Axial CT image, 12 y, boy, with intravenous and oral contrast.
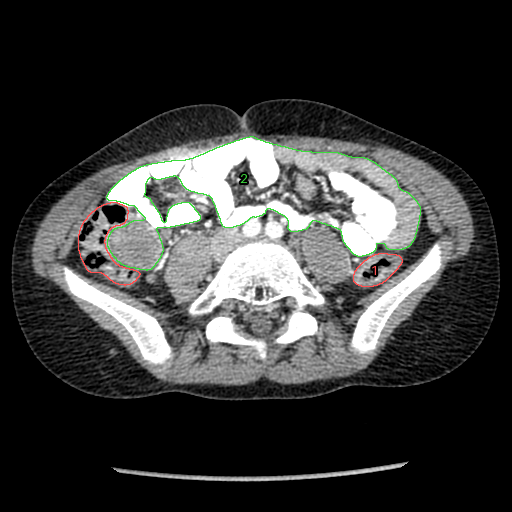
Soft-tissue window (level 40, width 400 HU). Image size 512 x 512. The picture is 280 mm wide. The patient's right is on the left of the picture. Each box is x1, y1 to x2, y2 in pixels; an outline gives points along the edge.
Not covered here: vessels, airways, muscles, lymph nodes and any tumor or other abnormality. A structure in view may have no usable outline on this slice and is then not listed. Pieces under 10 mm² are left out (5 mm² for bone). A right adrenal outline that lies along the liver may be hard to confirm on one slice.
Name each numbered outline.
1: large intestine
2: small intestine
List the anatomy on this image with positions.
- Large intestine: outline [110, 202, 122, 204, 128, 210, 125, 222, 112, 227, 108, 231, 104, 242, 107, 251, 117, 264, 140, 273, 136, 280, 130, 284, 118, 284, 100, 272, 88, 271, 78, 250, 78, 234, 83, 221, 97, 207]; outline [378, 253, 399, 255, 402, 259, 402, 262, 398, 268, 382, 283, 373, 286, 361, 286, 356, 284, 353, 281, 353, 274, 356, 268, 368, 257]
- Small intestine: outline [249, 136, 297, 150, 338, 152, 375, 162, 391, 174, 398, 186, 420, 206, 413, 241, 402, 249, 388, 249, 383, 243, 377, 243, 373, 252, 357, 256, 345, 245, 339, 229, 313, 220, 306, 229, 290, 231, 287, 219, 269, 208, 240, 225, 224, 227, 212, 199, 186, 189, 174, 175, 161, 179, 150, 177, 144, 194, 150, 198, 164, 222, 168, 209, 181, 202, 189, 202, 200, 219, 156, 229, 163, 251, 151, 269, 129, 267, 116, 260, 107, 246, 110, 232, 133, 220, 145, 218, 133, 205, 106, 198, 120, 179, 143, 165, 192, 158]
- Bones: outline [65, 268, 90, 286, 154, 318, 161, 328, 164, 339, 170, 349, 169, 357, 160, 363, 145, 359, 131, 334, 120, 322, 105, 310, 78, 297, 70, 290, 65, 278]; outline [257, 242, 277, 244, 286, 249, 305, 278, 321, 295, 323, 302, 306, 303, 299, 309, 296, 298, 286, 295, 271, 307, 261, 308, 242, 299, 228, 297, 210, 311, 192, 313, 191, 305, 205, 291, 228, 255, 238, 247]; outline [220, 316, 229, 318, 233, 327, 233, 331, 244, 339, 262, 342, 264, 344, 262, 349, 265, 353, 264, 357, 260, 355, 261, 353, 254, 345, 235, 344, 226, 341, 210, 340, 206, 336, 207, 325, 214, 318]; outline [297, 311, 307, 313, 313, 317, 315, 319, 317, 329, 312, 334, 303, 335, 293, 341, 287, 343, 278, 342, 276, 340, 287, 331, 289, 320, 291, 316]; outline [435, 245, 438, 246, 440, 252, 440, 266, 438, 269, 412, 290, 392, 311, 372, 349, 361, 352, 354, 347, 352, 339, 362, 314, 377, 299, 408, 276]
- Skin surface: outline [276, 99, 310, 100, 345, 110, 441, 154, 475, 182, 485, 198, 495, 230, 499, 295, 489, 329, 474, 352, 449, 373, 424, 383, 399, 387, 353, 386, 297, 399, 219, 400, 183, 393, 108, 398, 78, 390, 51, 373, 28, 345, 12, 297, 14, 239, 31, 202, 68, 169, 158, 114, 196, 104, 242, 110]